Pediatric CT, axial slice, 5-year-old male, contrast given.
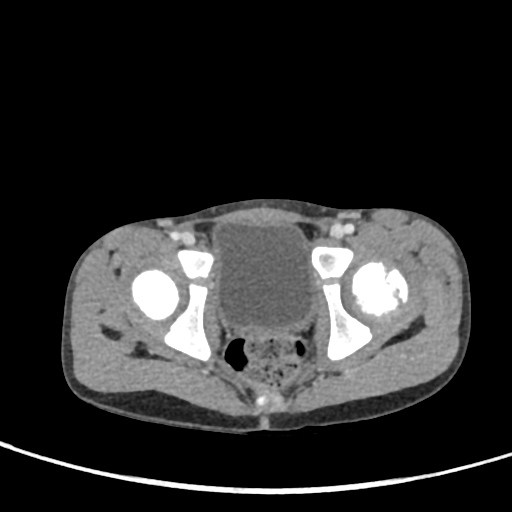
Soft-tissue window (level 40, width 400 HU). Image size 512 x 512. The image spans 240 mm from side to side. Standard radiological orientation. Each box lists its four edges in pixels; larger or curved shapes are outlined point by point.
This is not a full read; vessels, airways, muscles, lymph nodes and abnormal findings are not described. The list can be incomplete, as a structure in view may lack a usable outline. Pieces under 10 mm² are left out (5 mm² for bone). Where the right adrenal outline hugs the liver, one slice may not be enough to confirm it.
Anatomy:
| Label | Position |
|---|---|
| Head of the right femur | left=132, top=269, right=178, bottom=320; area 4.1 cm² |
| Bladder | outline (226, 219) (256, 223) (282, 221) (301, 231) (309, 254) (315, 304) (314, 315) (306, 325) (288, 332) (254, 333) (232, 329) (222, 322) (214, 302) (216, 254) (213, 229); area 22.8 cm² |
| Rectum | outline (237, 333) (300, 335) (307, 346) (307, 365) (304, 371) (293, 384) (279, 391) (261, 392) (243, 385) (224, 368) (220, 360) (224, 345); area 9.3 cm² |
| Head of the left femur | left=351, top=261, right=408, bottom=315; area 5.3 cm² |
| Remaining bones | outline (193, 284) (201, 286) (206, 290) (203, 305) (202, 326) (209, 347) (209, 355) (205, 359) (189, 355) (172, 347) (165, 341) (165, 336) (173, 323) (188, 307) (190, 287); left=178, top=250, right=212, bottom=277; left=312, top=247, right=352, bottom=277; outline (330, 284) (336, 284) (339, 287) (341, 305) (345, 311) (366, 326) (371, 335) (370, 339) (365, 344) (340, 359) (332, 359) (328, 355) (330, 313) (324, 288) |
| Body surface (skin) | outline (258, 198) (300, 200) (338, 208) (398, 208) (427, 216) (445, 228) (465, 259) (471, 295) (469, 340) (464, 357) (451, 379) (419, 403) (382, 417) (245, 434) (142, 421) (105, 411) (80, 399) (64, 375) (61, 336) (68, 282) (85, 250) (106, 233) (125, 224) |